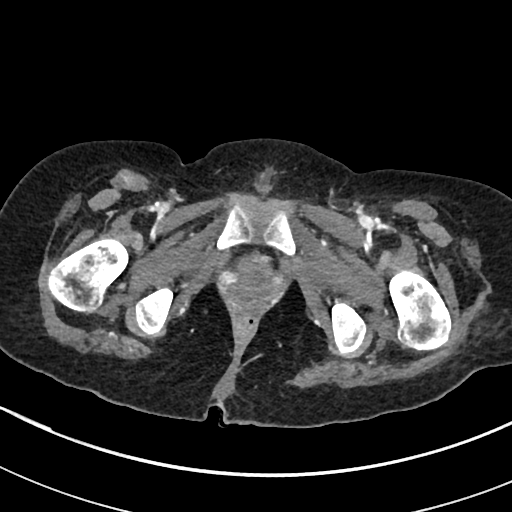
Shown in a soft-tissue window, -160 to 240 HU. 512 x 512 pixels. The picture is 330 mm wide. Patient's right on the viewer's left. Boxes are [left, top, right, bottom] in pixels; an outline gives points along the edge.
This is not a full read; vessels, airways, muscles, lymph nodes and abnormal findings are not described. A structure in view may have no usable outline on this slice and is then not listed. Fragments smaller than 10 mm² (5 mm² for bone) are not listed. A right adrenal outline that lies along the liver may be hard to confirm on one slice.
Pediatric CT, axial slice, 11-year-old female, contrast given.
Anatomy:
Urinary bladder: [240, 261, 269, 288]. The rectum is at [235, 314, 256, 337]. The right proximal femur is at outline 100,240 113,240 121,244 127,253 128,260 121,273 105,288 100,306 89,313 84,313 68,307 52,293 49,287 49,275 59,262 83,247. Left proximal femur: outline 406,271 425,279 435,289 449,314 449,335 445,342 433,349 416,349 403,344 398,339 397,331 400,321 390,295 389,283 393,276. Other bones at [136, 288, 172, 333]; outline 236,207 246,218 246,222 250,229 251,236 247,242 238,242 227,247 219,248 217,246 217,241 226,226 230,211; [264, 214, 295, 254]; [332, 303, 365, 353]. Skin surface: outline 254,138 304,144 361,172 397,169 443,174 479,182 509,195 510,365 478,371 440,399 415,409 364,421 292,429 227,425 214,417 184,421 142,413 30,371 1,352 0,208 35,165 62,148 97,140 155,142 186,160 195,160 221,144.